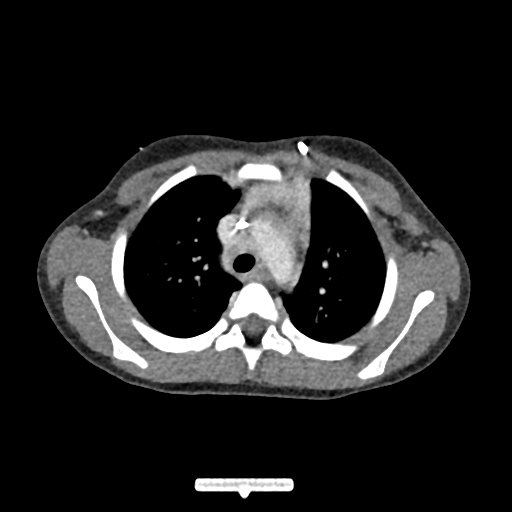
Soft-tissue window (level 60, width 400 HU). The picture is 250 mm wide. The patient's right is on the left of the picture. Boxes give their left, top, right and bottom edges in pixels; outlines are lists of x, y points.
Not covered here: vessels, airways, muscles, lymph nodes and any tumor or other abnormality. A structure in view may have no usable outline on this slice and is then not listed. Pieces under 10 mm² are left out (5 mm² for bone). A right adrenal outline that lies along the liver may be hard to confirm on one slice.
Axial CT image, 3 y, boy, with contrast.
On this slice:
Spinal canal: left=242, top=313, right=265, bottom=336
Right lung: outline (206, 174) (219, 176) (239, 190) (238, 200) (219, 220) (216, 232) (223, 266) (229, 270) (233, 263) (242, 272) (237, 275) (240, 285) (211, 328) (192, 337) (174, 337) (151, 326) (132, 303) (124, 283) (124, 254) (133, 229) (155, 201) (177, 184); 33.0 cm²
Left lung: outline (320, 180) (338, 188) (357, 205) (369, 224) (383, 260) (383, 284) (373, 312) (353, 332) (334, 341) (322, 341) (302, 332) (284, 304) (294, 294) (308, 260) (312, 246) (313, 185) with a hole (330, 244) (330, 268) (324, 270) (319, 263); 23.4 cm²
Thymus: left=242, top=181, right=295, bottom=210; 3.0 cm²
Esophagus: left=246, top=269, right=271, bottom=282
Bones: outline (79, 276) (84, 276) (93, 283) (97, 292) (100, 310) (109, 329) (121, 342) (145, 361) (146, 365) (144, 367) (132, 361) (120, 359) (114, 355) (112, 340) (100, 318) (98, 310) (89, 296) (76, 282) (76, 279); left=112, top=236, right=125, bottom=293; outline (135, 320) (161, 334) (174, 338) (192, 338) (198, 336) (210, 330) (221, 320) (224, 320) (227, 325) (225, 330) (215, 336) (210, 344) (206, 347) (200, 350) (176, 352) (164, 351) (153, 345) (136, 328) (134, 325); outline (190, 166) (193, 167) (195, 170) (192, 175) (174, 184) (159, 196) (155, 198) (154, 197) (157, 190) (165, 182) (174, 175); outline (235, 325) (238, 326) (241, 332) (243, 337) (243, 345) (246, 348) (259, 351) (259, 355) (253, 366) (249, 365) (244, 352) (239, 347) (232, 346) (224, 349) (218, 349) (216, 347) (216, 342) (218, 339) (228, 333) (231, 328); left=230, top=283, right=277, bottom=320; left=238, top=164, right=280, bottom=179; outline (271, 326) (275, 328) (275, 330) (280, 336) (289, 342) (291, 348) (287, 353) (282, 353) (271, 348) (265, 348) (262, 345) (262, 339) (267, 330); outline (286, 320) (300, 333) (312, 340) (325, 344) (339, 344) (344, 346) (351, 346) (353, 347) (353, 350) (348, 355) (340, 359) (319, 359) (307, 356) (300, 352) (291, 339) (282, 331) (282, 325); outline (331, 172) (335, 172) (338, 174) (356, 191) (362, 200) (364, 206) (362, 206) (344, 189) (328, 179) (328, 175); outline (427, 290) (433, 294) (433, 298) (417, 313) (406, 331) (396, 343) (387, 358) (383, 370) (379, 374) (372, 377) (361, 377) (360, 372) (380, 354) (390, 347) (402, 333) (410, 318) (416, 298) (420, 293); outline (390, 261) (393, 261) (397, 271) (397, 282) (395, 292) (392, 302) (386, 314) (381, 320) (375, 322) (374, 318) (384, 291) (388, 264)
Skin surface: outline (180, 134) (211, 134) (251, 141) (333, 134) (364, 142) (382, 154) (445, 227) (467, 265) (469, 299) (463, 318) (447, 346) (426, 367) (410, 377) (334, 399) (165, 393) (123, 381) (83, 357) (58, 330) (42, 299) (38, 285) (38, 262) (42, 249) (56, 227) (95, 196) (133, 154) (151, 142)